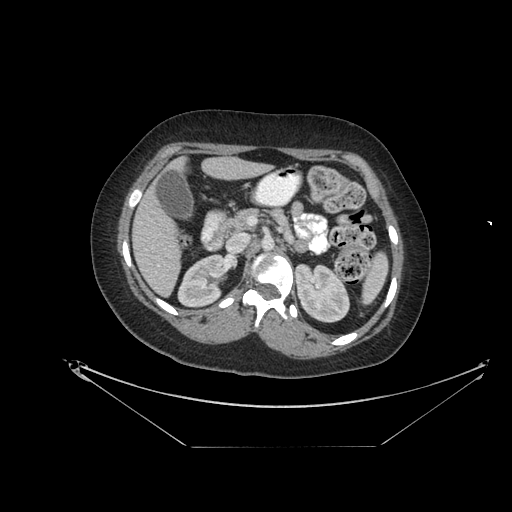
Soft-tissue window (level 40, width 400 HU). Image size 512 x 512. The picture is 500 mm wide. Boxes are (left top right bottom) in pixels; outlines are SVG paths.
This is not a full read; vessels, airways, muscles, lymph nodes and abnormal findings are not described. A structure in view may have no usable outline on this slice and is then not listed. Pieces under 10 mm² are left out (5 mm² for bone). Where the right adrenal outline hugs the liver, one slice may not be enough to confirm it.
Axial CT, 16 y, female, IV and oral contrast given.
On this slice:
Liver: outline M179 156H185L187 170L182 172L169 168L155 183L157 202L175 225L177 243L181 251V266L177 279L170 294L164 297L148 284L138 267L132 245V225L137 207L147 188L162 169Z; outline M220 156H234L257 163L269 164L273 166V168L252 177L239 179H221L207 174L201 167L202 162L205 159Z; about 50.5 cm² on this slice. The gallbladder is at outline M168 170H175L178 172L187 183L193 202V211L189 219L172 217L162 208L160 204L156 191L157 182L160 176Z; about 13.4 cm² on this slice. Large intestine at outline M182 232L190 235L192 238V242L190 246L187 248H183L178 240V237Z; outline M315 165H325L337 170L348 179L357 182L366 192L360 208L373 217L370 225L375 232L376 241L370 250L372 259L369 268L361 281L355 285L343 282L334 270L339 249L330 243L328 235L331 228L338 225L337 214L328 213L320 202H314L310 196L307 172Z with a hole M343 209L356 210L350 214H339Z; about 46.3 cm² on this slice. Right kidney at outline M214 254H219L222 257V266L217 283L220 295L214 301L206 305L197 307L184 305L178 299V290L185 273L199 260Z; about 16.6 cm² on this slice. Small intestine at outline M213 208L224 210L227 213V217L221 222L207 242L203 243L200 240V233L204 224L205 215L209 210Z; outline M295 200L302 203L305 213L321 214L326 218L328 224L326 240L329 247L324 252L320 254H315L309 250L304 253L297 252L282 237V234L277 231V223L266 211L267 209L281 208L285 214L293 237L296 240L297 237L291 217V204Z; about 24.5 cm² on this slice. Duodenum at outline M228 218H232L234 220L239 231L234 232L228 236L223 241L221 247L217 250H209L207 247L208 243L211 241L220 226Z; about 4.8 cm² on this slice. Pancreas at outline M255 208L257 209V214L255 216L249 215L245 219L246 222L250 226L255 227V229L247 230L240 227L235 218L236 213L243 209Z; about 3.1 cm² on this slice. The stomach is at outline M291 166L295 167L301 173L302 180L299 189L285 204L279 207H268L258 205L251 200L252 191L262 177L275 170Z; about 14.5 cm² on this slice. Spinal canal at outline M263 283L271 284L276 288V297L273 299H266L260 294L258 287L260 284Z. The left kidney is at outline M299 264H304L312 270L315 266L323 265L342 283L347 293L349 306L347 312L340 319L331 322L320 321L304 309L297 293L295 269Z; about 22.7 cm² on this slice. The spleen is at outline M378 253H383L386 256L388 263L387 273L383 284L377 294L370 301L364 304V284L372 263Z; about 7.6 cm² on this slice. The skeleton is at outline M124 242L127 244L128 247L130 258L129 265L126 263L122 252V245Z; outline M135 190H138L141 193V195L138 201L131 206L129 204L130 197Z; outline M157 299L162 300L170 305L177 313L173 314L166 311L159 305L156 301Z; (220 297 233 308); outline M277 255L285 258L292 272V284L290 290L282 301L285 308L283 312L286 317H283L279 312L271 307L264 312L258 324L256 325L257 307L254 304H249L247 302L244 303L242 298L243 295L250 289L255 290L265 300L275 298L279 299L282 296L278 288L273 283L261 282L257 278L260 274L264 273L276 263L274 258Z; (256 257 260 263); (289 305 297 317); outline M351 333L356 334V336L346 344L336 345L333 343L339 337Z; outline M393 278H395L396 281V290L391 301L387 305H385L390 284Z; outline M390 226H392L396 231V243H394L390 238L388 230Z. The outer skin contour is at outline M208 109L333 116L364 128L391 154L425 219L431 260L427 293L417 322L405 342L388 359L362 369L305 379H273L211 371L184 365L159 353L137 339L116 317L98 286L92 267L90 226L98 195L113 170L156 125L177 114Z.